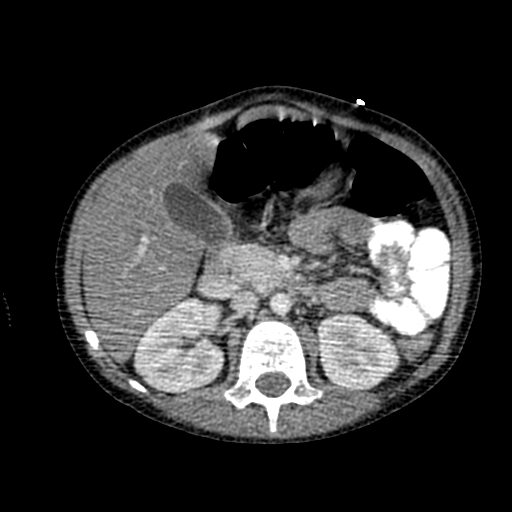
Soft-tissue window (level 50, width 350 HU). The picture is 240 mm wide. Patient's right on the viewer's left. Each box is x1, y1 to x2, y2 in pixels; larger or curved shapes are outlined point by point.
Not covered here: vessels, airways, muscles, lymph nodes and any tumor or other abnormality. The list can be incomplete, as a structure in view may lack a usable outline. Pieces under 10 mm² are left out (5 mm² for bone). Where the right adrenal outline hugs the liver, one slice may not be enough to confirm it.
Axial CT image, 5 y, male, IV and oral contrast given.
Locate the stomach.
Outline [338, 158, 341, 160, 343, 165, 343, 180, 341, 185, 330, 195, 317, 202, 312, 202, 308, 200, 305, 197, 305, 193, 309, 186, 330, 163]; area 2.2 cm².
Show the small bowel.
Outline [337, 208, 375, 218, 399, 217, 416, 230, 433, 227, 443, 231, 450, 248, 450, 283, 441, 314, 432, 327, 403, 333, 368, 313, 335, 309, 326, 303, 321, 294, 321, 287, 326, 282, 340, 277, 372, 281, 379, 277, 377, 268, 360, 253, 329, 256, 302, 251, 280, 233, 272, 221, 278, 214, 298, 209]; area 29.2 cm².
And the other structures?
- Liver: outline [204, 125, 215, 126, 222, 132, 207, 178, 207, 191, 200, 193, 178, 179, 170, 179, 160, 194, 170, 221, 201, 243, 202, 252, 191, 293, 150, 323, 127, 361, 121, 364, 111, 356, 98, 336, 82, 294, 84, 239, 94, 202, 116, 173, 139, 153, 166, 138]; outline [261, 103, 274, 103, 292, 106, 305, 110, 309, 115, 304, 115, 300, 113, 269, 113, 254, 118, 246, 122, 239, 128, 237, 126, 238, 116, 247, 108]; area 43.1 cm²
- Right kidney: outline [190, 299, 203, 300, 215, 309, 217, 334, 224, 353, 223, 368, 215, 378, 203, 385, 185, 391, 164, 391, 138, 376, 134, 369, 134, 355, 150, 326, 170, 309]; area 13.9 cm²
- Gallbladder: x1=163 y1=182 x2=230 y2=240; area 5.4 cm²
- Duodenum: x1=198 y1=241 x2=236 y2=299; area 4.0 cm²
- Large bowel: outline [275, 116, 313, 118, 365, 132, 408, 155, 421, 167, 436, 190, 446, 223, 442, 226, 417, 226, 399, 215, 371, 215, 345, 200, 340, 194, 346, 182, 346, 161, 338, 155, 331, 157, 319, 169, 304, 190, 262, 197, 236, 206, 221, 204, 210, 191, 220, 143, 254, 120]; x1=398 y1=332 x2=432 y2=362; area 35.2 cm²
- Pancreas: x1=236 y1=243 x2=279 y2=274; area 2.6 cm²
- Left kidney: outline [335, 314, 361, 318, 379, 327, 391, 338, 397, 350, 398, 360, 377, 385, 367, 389, 351, 389, 334, 383, 327, 376, 320, 358, 317, 330, 324, 318]; area 10.4 cm²
- Bone: x1=85 y1=331 x2=98 y2=348; x1=130 y1=380 x2=145 y2=391; outline [262, 322, 279, 322, 292, 329, 301, 347, 306, 381, 321, 392, 319, 397, 303, 404, 282, 403, 278, 408, 274, 431, 270, 427, 268, 411, 262, 403, 251, 401, 240, 408, 230, 403, 224, 395, 239, 378, 242, 352, 248, 334] with a hole [275, 369, 284, 372, 292, 384, 279, 397, 270, 398, 260, 393, 254, 382, 261, 373]
- Body surface (skin): outline [268, 85, 304, 88, 359, 102, 399, 120, 425, 138, 453, 169, 470, 200, 480, 237, 481, 283, 473, 320, 460, 353, 447, 373, 417, 399, 373, 423, 333, 437, 298, 443, 237, 443, 210, 439, 164, 425, 118, 401, 96, 383, 76, 356, 60, 320, 55, 255, 62, 222, 74, 196, 111, 151, 167, 118, 242, 90]